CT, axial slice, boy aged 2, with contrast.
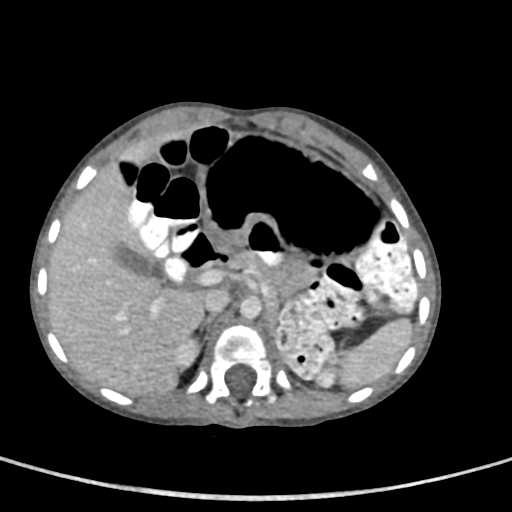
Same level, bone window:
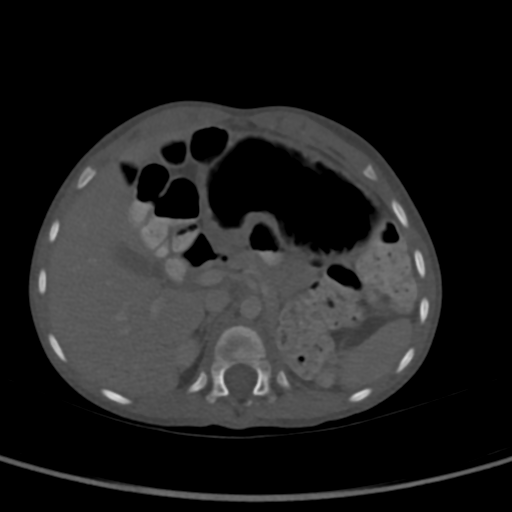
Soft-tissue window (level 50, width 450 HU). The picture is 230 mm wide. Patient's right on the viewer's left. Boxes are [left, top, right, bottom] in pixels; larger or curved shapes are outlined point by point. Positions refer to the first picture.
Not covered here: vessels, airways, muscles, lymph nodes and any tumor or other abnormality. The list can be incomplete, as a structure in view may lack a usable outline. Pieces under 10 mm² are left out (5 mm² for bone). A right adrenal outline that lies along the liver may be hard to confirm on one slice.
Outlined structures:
- Vertebral canal: [224, 365, 256, 397]
- Liver: outline 165,133 168,133 147,157 120,159 116,163 130,195 127,222 154,258 149,259 122,242 113,245 111,256 122,267 160,286 200,295 204,311 192,333 174,347 173,362 178,375 176,385 161,395 143,396 103,385 73,364 52,326 47,276 62,224 77,197 110,162 127,150
- Gallbladder: outline 116,244 127,245 133,248 148,260 153,260 157,257 160,258 162,260 162,266 165,272 165,281 163,283 158,283 132,271 119,263 112,253 112,249
- Spleen: outline 401,317 410,321 412,336 400,359 386,373 367,385 351,390 344,388 340,383 340,366 345,353 365,340 386,322
- Stomach: outline 252,130 275,134 308,148 344,171 379,202 385,219 361,251 342,259 298,254 282,242 274,225 260,216 250,221 245,240 239,247 220,243 209,234 203,224 202,171 238,135
- Pancreas: outline 246,251 252,252 260,258 271,274 275,284 278,305 273,334 270,328 268,318 269,292 262,275 257,269 253,267 248,266 232,269 228,266 228,261 232,256 240,252
- Duodenum: outline 201,229 203,229 217,244 234,252 227,259 225,267 210,267 200,271 192,272 189,268 188,263 180,256 180,254 194,240
- Small bowel: outline 257,218 268,221 274,228 282,245 292,253 305,257 306,265 318,272 315,278 283,300 280,298 278,287 266,262 255,251 243,249 252,221
- Large bowel: outline 207,124 221,124 234,133 229,143 200,172 200,225 178,254 188,267 188,274 181,283 174,285 168,278 163,258 156,255 129,222 132,195 120,175 118,163 143,161 165,140; outline 389,219 400,228 409,250 418,292 415,311 409,316 369,317 356,328 332,330 329,335 343,353 338,366 339,384 335,388 325,388 301,378 280,359 276,351 275,332 281,305 318,277 319,270 307,264 309,259 337,261 352,258 369,246 381,225
- Right adrenal: [199, 313, 215, 345]
- Right kidney: [174, 337, 200, 371]
- Bone: [38, 272, 45, 290]; [49, 223, 59, 239]; [49, 336, 63, 357]; [78, 168, 94, 186]; [104, 390, 127, 403]; outline 234,326 249,328 259,337 264,349 264,358 269,367 269,389 265,394 257,395 254,392 257,380 256,371 249,364 236,361 229,366 224,374 226,393 212,401 208,398 212,389 212,382 209,379 200,389 192,390 191,387 201,374 208,377 211,374 218,341 227,329; [278, 373, 287, 385]; [352, 389, 369, 401]; [364, 167, 374, 177]; [392, 203, 407, 224]; [399, 350, 413, 369]; [414, 252, 425, 274]; [420, 300, 429, 319]
- Body surface (skin): outline 175,102 203,102 235,108 285,107 311,112 359,136 392,170 415,207 433,246 441,294 437,324 425,356 412,375 390,395 357,413 312,425 241,429 160,425 105,409 78,392 55,368 41,343 30,306 32,259 48,210 69,174 101,139 131,118